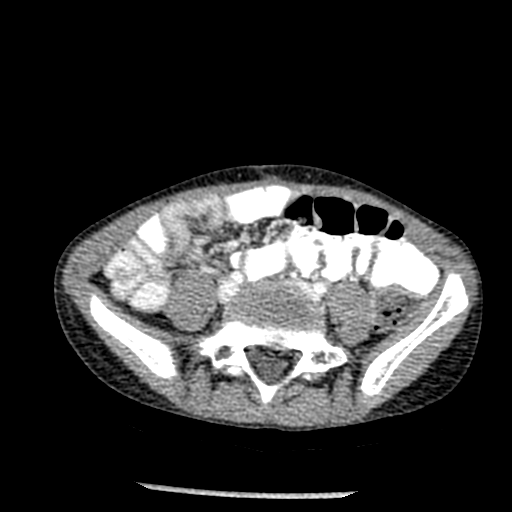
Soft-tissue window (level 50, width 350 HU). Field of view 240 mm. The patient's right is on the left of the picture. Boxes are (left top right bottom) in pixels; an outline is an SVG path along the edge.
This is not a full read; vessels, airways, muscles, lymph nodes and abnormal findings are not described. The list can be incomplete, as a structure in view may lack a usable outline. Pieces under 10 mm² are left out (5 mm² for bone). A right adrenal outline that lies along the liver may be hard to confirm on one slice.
Pediatric CT, axial slice, male, 6 years old, with intravenous and oral contrast.
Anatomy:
| Label | Position |
|---|---|
| Small bowel | outline M265 184H281L297 190L282 205L277 216L261 217L248 223L224 220L197 260L174 267L170 274L169 295L158 312L131 310L124 301L110 296L109 279L102 270L103 263L168 197L191 191L227 195Z; area 22.8 cm² |
| Large bowel | outline M304 191L342 196L356 204L369 202L382 206L404 222L407 229L404 238L427 255L441 274L427 294L421 296L424 303L410 320L388 331H379L372 326V291L378 286H399L398 283L373 284L355 272L334 280L324 278L316 270L305 278L294 266L249 281L243 272L230 265L229 257L235 251L277 242L287 236L292 224L282 210L294 196Z; area 30.8 cm² |
| Bone | outline M93 295L120 319L163 344L170 352L169 355L174 366L175 374L169 377L159 376L129 347L106 331L94 319L90 311V302Z; outline M236 321L261 329L306 333L319 331L331 346L342 350L346 360L324 371L301 372L291 377L303 355L299 349L287 347L276 340L246 345L243 352L253 374L267 386H277L271 398L264 402L258 387L245 370L231 373L228 371L230 365L225 363L216 367L209 355L201 353L203 349L201 342L214 336L227 323Z; outline M450 274L459 276L467 297V305L414 347L392 371L379 392L371 395L365 393L361 388L362 380L371 363L388 348L409 335L424 321L437 303Z |
| Body surface (skin) | outline M255 164L309 165L351 177L438 223L467 246L482 281V325L471 364L449 394L414 413L348 427L311 432L242 429L189 419L137 403L108 387L84 365L66 339L54 300L55 271L67 245L94 222L153 192L213 170Z |